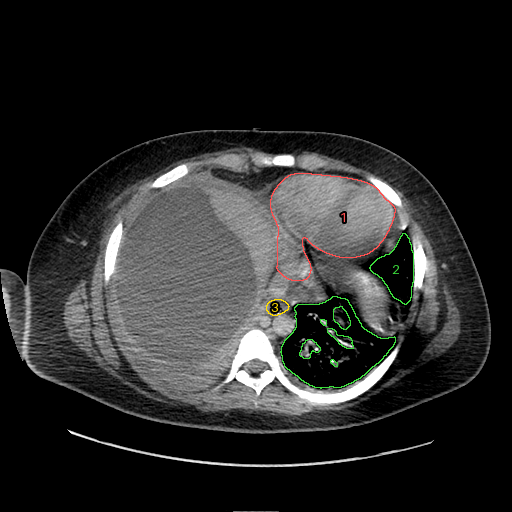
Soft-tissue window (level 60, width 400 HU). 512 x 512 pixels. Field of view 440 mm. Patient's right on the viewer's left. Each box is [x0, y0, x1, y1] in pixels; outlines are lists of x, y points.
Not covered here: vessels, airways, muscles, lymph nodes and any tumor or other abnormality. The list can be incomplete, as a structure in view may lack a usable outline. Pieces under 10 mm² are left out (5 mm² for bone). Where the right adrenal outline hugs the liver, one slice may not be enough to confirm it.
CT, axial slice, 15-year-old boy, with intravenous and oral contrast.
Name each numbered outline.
1: heart
2: left lung
3: esophagus
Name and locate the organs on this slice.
Liver at outline 178,183 204,184 245,197 270,227 275,253 272,270 225,371 208,387 193,392 166,389 142,371 122,337 114,302 117,257 129,221 155,193; outline 352,270 363,271 374,278 385,289 387,295 387,308 393,323 392,333 385,334 376,330 365,318 356,290 346,280 347,275. Spinal canal: [245, 359, 264, 372]. Esophagus: [266, 299, 289, 315]. Heart at outline 294,173 347,177 376,187 395,208 383,240 367,254 339,257 318,249 304,237 303,250 311,267 309,276 303,280 283,276 276,268 278,227 271,212 270,199 277,185. The left lung is at outline 332,296 347,299 365,329 381,338 394,336 395,342 386,355 360,378 341,387 320,388 309,385 287,369 280,351 284,340 296,326 294,307 297,304 318,304 with a hole 340,306 350,321 345,329 333,318 333,310 with a hole 328,328 337,335 349,337 353,347 340,344 327,331 with a hole 308,339 320,349 317,352 312,350 310,356 304,358 299,353; outline 402,233 405,233 409,238 413,252 413,282 411,287 411,297 406,304 394,298 382,279 369,268 377,258 388,254 394,248. The bones are at outline 120,223 122,233 116,254 114,270 108,279 106,279 104,267 106,248 112,232; outline 182,165 184,165 187,169 187,172 185,174 163,186 157,187 153,185 159,177; outline 253,329 260,330 268,337 272,353 287,380 298,389 312,393 331,394 345,391 364,380 394,351 396,352 387,369 370,387 355,397 344,401 324,404 310,402 290,390 275,376 257,394 252,387 242,383 234,376 226,381 241,339 with a hole 256,357 267,361 272,369 266,370 258,379 251,378 243,370 237,370 242,363; [264, 156, 293, 165]; outline 371,178 379,180 389,186 397,194 401,204 396,205 390,201 371,181; [402, 224, 405, 228]; [414, 242, 427, 287]. Skin surface at outline 254,129 329,132 360,138 397,154 431,183 449,209 467,245 489,311 489,351 483,366 469,382 399,413 346,429 297,434 227,433 134,417 47,381 29,368 10,327 1,293 1,272 22,274 26,270 40,234 72,189 113,156 148,140 197,130.